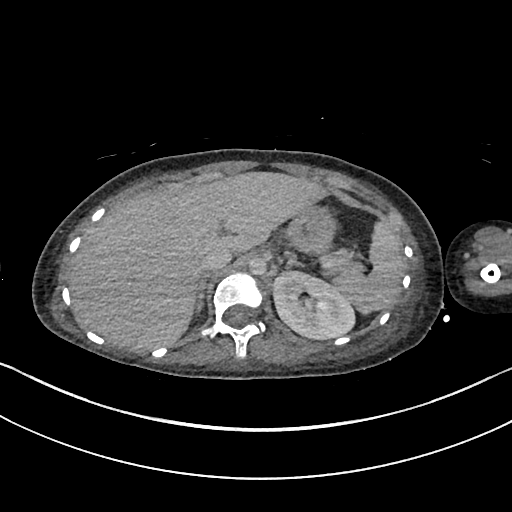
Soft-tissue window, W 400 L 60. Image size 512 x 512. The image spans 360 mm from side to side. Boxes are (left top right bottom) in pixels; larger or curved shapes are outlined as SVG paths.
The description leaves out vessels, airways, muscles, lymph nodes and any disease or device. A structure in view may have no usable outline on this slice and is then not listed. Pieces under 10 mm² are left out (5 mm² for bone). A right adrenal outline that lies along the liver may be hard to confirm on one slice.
CT, axial slice, girl, 16 years old, contrast given.
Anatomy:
[{"structure": "liver", "location": ["outline M245 172L303 178L324 186L327 191L320 199L280 223L262 242L250 249L241 253L225 248L211 251L203 261L189 324L177 339L147 352H132L112 345L80 325L70 297L72 264L81 241L108 211L134 196L189 189Z"], "area": "about 120.2 cm² on this slice"},
{"structure": "right adrenal gland", "location": ["outline M205 277H207L208 280L204 294V301L200 311L196 314L198 286L200 281Z"], "area": "about 1.4 cm² on this slice"},
{"structure": "spinal canal", "location": ["(222 304 255 329)"]},
{"structure": "left kidney", "location": ["outline M285 271L302 272L333 287L353 308L355 314L353 327L343 335L324 340L310 339L289 327L280 317L273 296L274 281Z"], "area": "about 20.7 cm² on this slice"},
{"structure": "left adrenal gland", "location": ["(284 259 303 269)"]},
{"structure": "stomach", "location": ["(286 205 336 256)"], "area": "about 9.8 cm² on this slice"},
{"structure": "pancreas", "location": ["(317 249 367 276)"], "area": "about 4.7 cm² on this slice"},
{"structure": "spleen", "location": ["outline M377 221L387 225L397 235L403 253V272L399 286L391 300L375 311L362 313L332 283V280L342 274L365 276L372 271L373 265L369 254Z"], "area": "about 16.9 cm² on this slice"},
{"structure": "skeleton", "location": ["(62 288 70 304)", "(70 238 80 251)", "(87 332 103 343)", "(92 209 103 220)", "(152 347 166 357)", "outline M233 274H246L251 277L261 295V300L258 305L253 307L245 303H234L228 306L221 315L222 322L232 328L240 330L247 325H254L259 330L248 338L245 344V354L243 356L236 352V343L230 333L217 331L213 336L209 333H202L204 330L212 328L216 322L214 296L218 285L225 278Z", "(335 337 349 344)", "(380 313 389 323)", "(403 276 409 287)", "(404 247 411 256)", "(480 263 500 282)"]},
{"structure": "outer skin contour", "location": ["outline M224 148L314 152L370 170L398 186L415 202L431 225L443 257L451 241L467 227L486 220L510 222L511 312L474 311L459 304L445 288L442 291L444 306L430 329L417 344L394 358L342 375L281 379H204L164 375L107 359L62 339L48 329L34 308L32 283L46 243L67 215L104 183L133 166L166 156Z"]}]